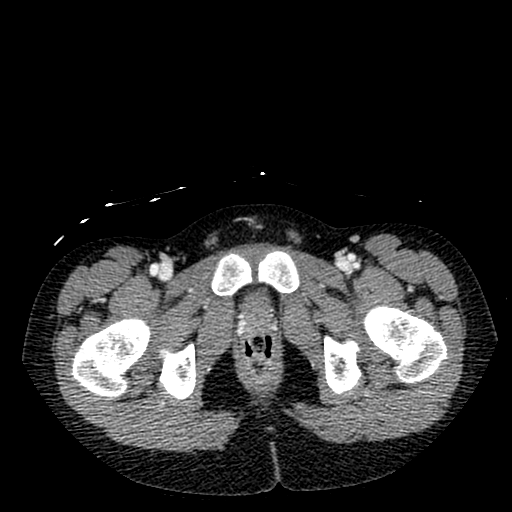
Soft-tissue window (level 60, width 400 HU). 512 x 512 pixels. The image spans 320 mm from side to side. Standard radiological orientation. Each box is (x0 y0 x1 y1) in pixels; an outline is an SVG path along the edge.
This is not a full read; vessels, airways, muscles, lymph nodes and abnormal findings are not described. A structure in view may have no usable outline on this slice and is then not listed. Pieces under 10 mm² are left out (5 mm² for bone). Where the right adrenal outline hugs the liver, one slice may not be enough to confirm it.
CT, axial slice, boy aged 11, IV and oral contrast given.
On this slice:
Urinary bladder: (241 286 273 324)
Rectum: (240 326 278 383)
Right proximal femur: outline M132 317L141 318L149 323L150 338L143 354L124 374L127 383L125 392L120 397L107 398L87 390L78 383L72 372V363L78 347L86 338L106 326Z
Left proximal femur: outline M383 305L395 307L427 322L441 336L447 354L434 374L417 383H405L396 377L395 369L398 362L370 340L363 324L368 309Z
Other bones: (159 344 196 399); (211 254 251 295); (258 251 299 293); (324 336 361 393)
Skin surface: outline M238 204L284 205L338 227L387 222L422 226L448 240L473 271L495 328L491 354L475 386L442 430L389 473L359 485L325 491H293L279 487L256 495L207 496L151 487L128 477L88 448L58 417L32 379L23 355L28 319L40 286L63 256L83 244L102 238L170 236L215 210Z